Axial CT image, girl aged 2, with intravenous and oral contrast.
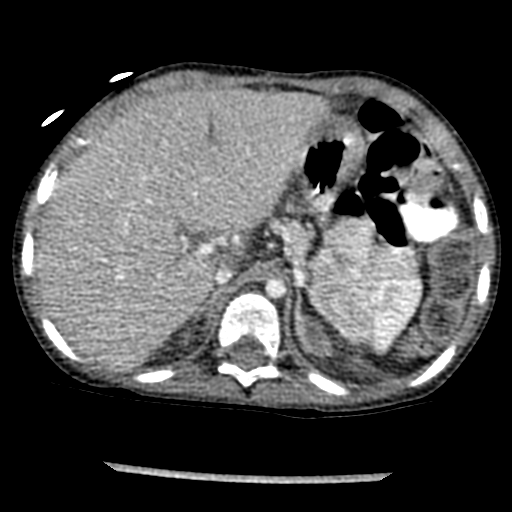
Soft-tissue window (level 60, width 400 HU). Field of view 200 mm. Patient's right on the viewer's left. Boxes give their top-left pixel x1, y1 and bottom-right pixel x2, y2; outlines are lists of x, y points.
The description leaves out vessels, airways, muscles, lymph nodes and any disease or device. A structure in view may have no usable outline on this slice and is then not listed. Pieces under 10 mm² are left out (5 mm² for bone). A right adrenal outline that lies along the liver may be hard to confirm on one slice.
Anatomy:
| Label | Position |
|---|---|
| Spinal canal | x1=228 y1=337 x2=267 y2=369 |
| Liver | outline [194, 89, 314, 94, 323, 97, 328, 106, 301, 143, 281, 195, 260, 222, 242, 228, 208, 228, 186, 223, 177, 226, 174, 245, 219, 270, 205, 300, 133, 367, 96, 363, 64, 338, 48, 316, 39, 294, 35, 248, 44, 206, 78, 154, 126, 108, 155, 95]; 73.7 cm² |
| Stomach | outline [333, 116, 347, 117, 352, 120, 357, 130, 359, 148, 353, 165, 330, 201, 323, 207, 315, 208, 308, 204, 301, 191, 298, 181, 300, 163, 312, 134, 327, 118]; 6.0 cm² |
| Pancreas | x1=268 y1=216 x2=312 y2=264; 2.1 cm² |
| Small intestine | outline [406, 129, 419, 140, 410, 175, 411, 185, 422, 190, 443, 191, 455, 208, 456, 225, 449, 232, 415, 247, 422, 281, 421, 296, 393, 341, 378, 353, 343, 335, 315, 308, 310, 299, 308, 273, 322, 242, 318, 214, 329, 207, 354, 177, 366, 142, 376, 136]; 29.8 cm² |
| Large intestine | x1=355 y1=96 x2=407 y2=135; outline [466, 225, 473, 227, 475, 235, 475, 267, 460, 325, 429, 359, 392, 363, 389, 360, 391, 351, 416, 320, 427, 297, 426, 249]; x1=413 y1=141 x2=450 y2=189; 13.3 cm² |
| Right adrenal gland | x1=192 y1=296 x2=215 y2=327 |
| Left adrenal gland | outline [298, 289, 301, 293, 301, 312, 304, 315, 312, 317, 320, 325, 329, 339, 319, 334, 308, 324, 306, 326, 305, 336, 315, 356, 303, 350, 296, 337, 294, 309, 296, 305, 296, 290]; 1.2 cm² |
| Bones | x1=22 y1=233 x2=33 y2=274; x1=37 y1=168 x2=57 y2=203; outline [44, 320, 47, 320, 54, 326, 66, 343, 66, 345, 71, 348, 71, 351, 77, 358, 76, 359, 66, 355, 55, 345, 46, 333, 43, 326]; x1=137 y1=370 x2=171 y2=382; x1=218 y1=364 x2=278 y2=385; x1=219 y1=293 x2=279 y2=356; x1=310 y1=373 x2=344 y2=394; outline [452, 347, 453, 355, 450, 358, 450, 360, 437, 373, 421, 383, 415, 385, 411, 384, 412, 381, 424, 373, 447, 349]; x1=474 y1=198 x2=488 y2=232; x1=477 y1=266 x2=489 y2=302 |
| Skin surface | outline [176, 62, 215, 62, 296, 73, 339, 69, 375, 72, 416, 90, 449, 121, 475, 158, 491, 193, 501, 236, 501, 267, 495, 301, 485, 328, 461, 364, 440, 387, 409, 403, 361, 415, 208, 405, 154, 399, 88, 385, 67, 375, 44, 352, 22, 312, 12, 273, 14, 226, 28, 183, 54, 145, 93, 104, 132, 78] |